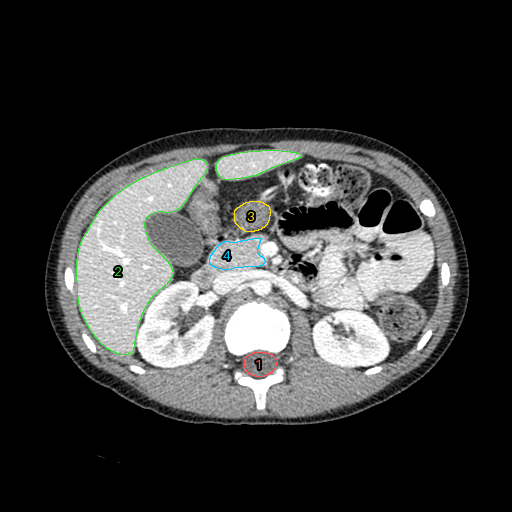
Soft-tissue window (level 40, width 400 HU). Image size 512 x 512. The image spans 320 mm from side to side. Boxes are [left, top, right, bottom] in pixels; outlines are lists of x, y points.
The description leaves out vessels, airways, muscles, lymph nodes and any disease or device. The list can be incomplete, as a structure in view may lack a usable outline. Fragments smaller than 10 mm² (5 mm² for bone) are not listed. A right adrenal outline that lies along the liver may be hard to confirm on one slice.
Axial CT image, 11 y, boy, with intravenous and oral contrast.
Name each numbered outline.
1: vertebral canal
2: liver
3: stomach
4: pancreas
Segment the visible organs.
- Liver: outline 196,158 204,160 207,169 183,205 171,212 154,212 144,223 149,241 168,261 173,274 145,307 132,353 111,351 91,332 79,308 76,259 80,242 98,211 123,188 153,172; outline 260,150 290,151 299,153 301,156 248,177 223,179 218,175 215,166 221,157 239,152
- Right kidney: outline 178,282 191,282 196,286 197,292 191,306 179,314 178,325 169,334 173,338 182,337 205,314 213,317 213,326 207,346 196,359 181,365 161,367 148,362 142,356 138,347 138,333 151,303 166,288
- Gallbladder: outline 158,213 180,215 195,226 201,237 202,249 199,257 194,262 189,265 179,265 167,258 154,245 146,230 146,220 150,216
- Large bowel: outline 207,178 213,181 218,189 218,216 220,224 217,234 218,241 215,244 208,246 210,251 201,266 182,275 180,269 195,264 200,259 206,245 202,232 189,216 187,207 195,191; outline 305,163 358,165 369,173 369,190 366,194 355,199 335,198 317,205 307,205 306,198 308,194 299,188 296,179 294,178 286,186 280,181 277,174 280,166 289,165 293,167 296,177 300,167; outline 389,290 412,297 426,312 427,318 423,327 408,341 398,341 391,338 383,330 378,321 377,314 379,307 372,305 372,303 384,292
- Duodenum: outline 206,264 216,270 219,270 219,272 213,277 210,285 207,288 203,289 192,280 191,275 193,272 200,269; outline 289,252 305,254 311,257 316,262 317,274 314,281 308,287 300,287 274,271 274,268 276,266 284,262 284,255
- Pancreas: outline 252,238 261,239 257,252 265,260 262,265 221,269 214,267 209,263 210,255 217,245 221,242 236,242
- Stomach: outline 249,201 260,201 269,206 269,220 267,224 261,229 254,231 245,231 240,228 234,221 234,210 243,203
- Vertebral canal: outline 254,352 266,352 275,356 277,362 272,372 263,376 255,376 251,375 246,371 244,367 244,359 247,355
- Small bowel: outline 382,187 388,189 394,199 411,201 423,218 423,228 434,247 430,269 412,290 386,289 363,310 329,308 318,304 312,298 312,292 326,242 320,239 305,249 287,249 277,234 280,216 297,206 314,207 332,200 358,200
- Left kidney: outline 344,309 366,314 384,333 388,343 388,352 379,362 371,365 345,367 326,360 316,351 312,333 314,326 324,316
- Bone: [65, 268, 73, 290]; [82, 334, 95, 351]; [130, 365, 144, 373]; outline 254,301 258,304 263,302 286,316 289,323 287,342 277,352 254,349 242,354 233,353 228,349 225,340 226,325 240,306; outline 279,368 283,371 282,380 269,386 265,394 264,407 262,409 259,409 257,407 253,390 249,386 241,385 235,377 235,375 237,372 239,372 243,376 247,376 253,379 263,379 269,375 273,375; [366, 367, 381, 374]; [417, 330, 431, 349]; [420, 200, 434, 216]; [441, 263, 449, 285]
- Body surface (skin): outline 205,128 330,128 355,132 399,150 437,185 449,203 461,232 467,257 469,292 457,332 441,357 422,377 377,405 332,421 304,425 226,425 179,421 140,407 90,378 72,360 52,327 44,292 50,244 64,209 92,175 123,153 157,138